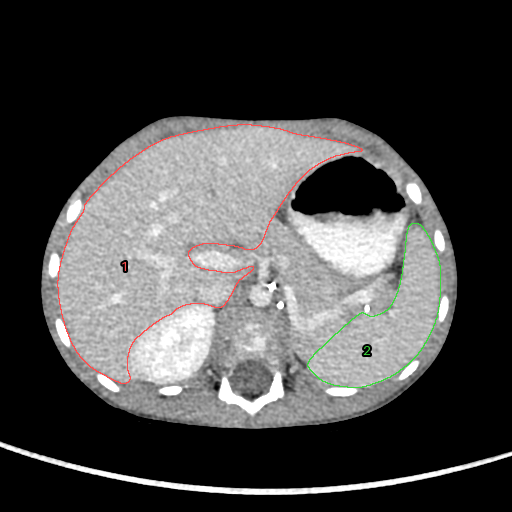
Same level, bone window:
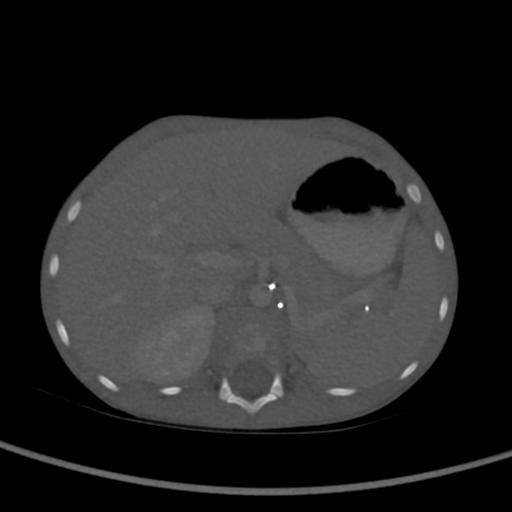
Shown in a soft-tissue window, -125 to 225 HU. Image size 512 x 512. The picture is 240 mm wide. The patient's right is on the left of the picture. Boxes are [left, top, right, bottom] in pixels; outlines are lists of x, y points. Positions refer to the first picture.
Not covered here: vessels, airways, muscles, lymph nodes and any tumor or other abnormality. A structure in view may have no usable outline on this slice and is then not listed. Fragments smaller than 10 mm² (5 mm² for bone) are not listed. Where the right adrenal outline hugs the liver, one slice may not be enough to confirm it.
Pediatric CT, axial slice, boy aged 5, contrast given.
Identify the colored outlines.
1: liver
2: spleen
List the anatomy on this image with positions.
Vertebral canal: outline 244,360 256,360 265,365 271,371 273,378 269,389 265,393 255,396 247,396 236,393 232,389 229,378 237,364
Liver: outline 237,124 280,128 345,142 362,150 336,155 310,169 288,193 256,248 244,249 217,243 193,247 188,255 198,267 222,272 234,272 248,266 253,266 253,269 238,281 223,306 186,304 145,330 129,349 129,381 115,381 90,367 79,356 64,325 57,280 70,231 84,204 98,187 148,146 178,134; area 81.8 cm²
Spleen: outline 411,223 420,224 426,231 440,265 438,312 426,342 406,366 381,381 362,387 322,381 307,366 313,354 359,313 373,316 392,303 400,283 406,233; area 21.7 cm²
Stomach: outline 359,152 369,153 385,163 411,203 401,260 391,269 367,280 350,279 326,264 298,238 284,216 288,196 305,175 332,158; area 26.1 cm²
Pancreas: outline 274,218 278,219 307,249 340,276 358,283 371,281 363,287 341,296 290,282 287,275 291,262 287,256 282,254 261,255 257,250; area 6.5 cm²
Small bowel: outline 390,283 395,286 395,293 385,309 375,314 371,314 363,310 356,312 305,361 300,359 290,339 290,333 293,327 305,332 317,331 349,310 367,304 374,298 376,291 379,288; outline 294,286 302,286 310,290 332,296 337,298 337,301 317,313 312,315 304,315 298,307 293,288; area 5.7 cm²
Right kidney: outline 188,305 205,305 214,313 211,345 202,365 191,376 177,383 151,383 133,376 129,372 129,355 135,341 156,323; area 10.9 cm²
Bone: [48, 254, 59, 276]; [56, 319, 69, 346]; [66, 200, 81, 222]; [98, 374, 118, 391]; [160, 385, 181, 395]; outline 277,372 280,374 283,395 273,401 264,404 252,414 239,405 234,403 229,404 224,400 220,399 219,397 222,379 224,377 227,380 231,391 234,394 240,396 249,402 253,402 269,392 274,376; [326, 387, 356, 396]; [399, 361, 418, 379]; [406, 183, 421, 203]; [434, 230, 444, 250]; [439, 296, 448, 321]
Body surface (skin): outline 183,115 346,120 383,139 419,176 433,198 451,239 457,293 451,325 441,349 428,368 401,394 369,413 336,423 216,430 161,423 121,411 99,398 72,372 50,335 42,308 42,259 52,226 73,190 119,143 156,120